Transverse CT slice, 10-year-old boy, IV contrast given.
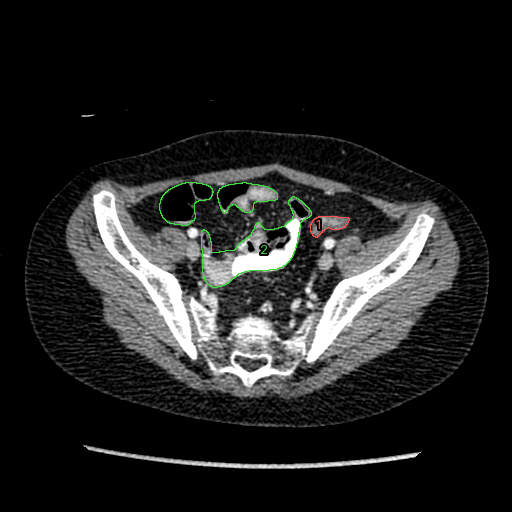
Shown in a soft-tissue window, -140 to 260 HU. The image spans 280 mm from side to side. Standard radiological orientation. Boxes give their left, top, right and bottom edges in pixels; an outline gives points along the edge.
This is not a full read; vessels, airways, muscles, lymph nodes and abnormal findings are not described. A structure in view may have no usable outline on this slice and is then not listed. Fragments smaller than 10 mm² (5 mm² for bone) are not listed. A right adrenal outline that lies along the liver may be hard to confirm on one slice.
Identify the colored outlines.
1: large intestine
2: small intestine
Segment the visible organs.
| Organ or tissue | Where |
|---|---|
| Small intestine | left=159, top=182, right=213, bottom=225; outline (292, 196) (301, 200) (309, 208) (311, 215) (300, 223) (296, 247) (290, 260) (277, 269) (239, 273) (221, 286) (212, 287) (207, 284) (202, 272) (201, 231) (204, 229) (208, 232) (212, 252) (233, 250) (251, 233) (257, 222) (265, 229) (273, 229) (289, 221) (293, 214) (288, 200); left=217, top=182, right=277, bottom=212 |
| Large intestine | left=310, top=216, right=349, bottom=237 |
| Bones | outline (103, 190) (113, 195) (117, 218) (135, 249) (151, 264) (170, 273) (177, 280) (181, 290) (181, 301) (189, 321) (191, 342) (196, 350) (195, 358) (192, 358) (174, 337) (141, 281) (105, 246) (97, 226) (93, 204) (94, 195); outline (192, 298) (197, 303) (200, 310) (203, 313) (203, 315) (198, 318) (201, 324) (200, 329) (208, 333) (213, 332) (209, 335) (206, 340) (198, 340) (202, 336) (198, 331) (196, 321) (191, 311) (190, 301); left=205, top=320, right=215, bottom=330; outline (235, 351) (243, 354) (256, 356) (249, 357) (246, 355) (236, 354) (233, 357) (233, 362) (247, 372) (254, 372) (265, 366) (269, 362) (268, 359) (264, 356) (258, 357) (260, 354) (267, 354) (271, 356) (271, 360) (269, 362) (271, 368) (281, 372) (292, 370) (289, 374) (286, 375) (272, 373) (259, 377) (250, 385) (246, 385) (242, 379) (233, 372) (214, 372) (210, 367) (209, 363) (211, 363) (217, 370) (228, 366) (234, 367) (235, 366) (232, 363) (231, 356); outline (255, 325) (273, 332) (268, 338) (263, 338) (265, 346) (261, 342) (252, 343) (250, 341) (247, 341) (244, 345) (237, 341) (235, 334) (233, 332) (234, 330) (242, 330) (250, 328); left=285, top=336, right=305, bottom=353; outline (421, 214) (426, 214) (433, 222) (412, 266) (399, 279) (374, 294) (351, 319) (350, 325) (346, 324) (314, 360) (307, 361) (316, 326) (336, 286) (342, 280) (367, 271) (382, 262) (403, 241) |
| Skin surface | outline (228, 129) (318, 134) (348, 140) (440, 183) (461, 199) (485, 240) (489, 286) (483, 317) (471, 349) (445, 381) (412, 401) (360, 421) (306, 429) (257, 428) (185, 418) (115, 399) (74, 379) (47, 355) (28, 315) (24, 267) (32, 230) (48, 203) (70, 180) (96, 164) (147, 152) (195, 134) |